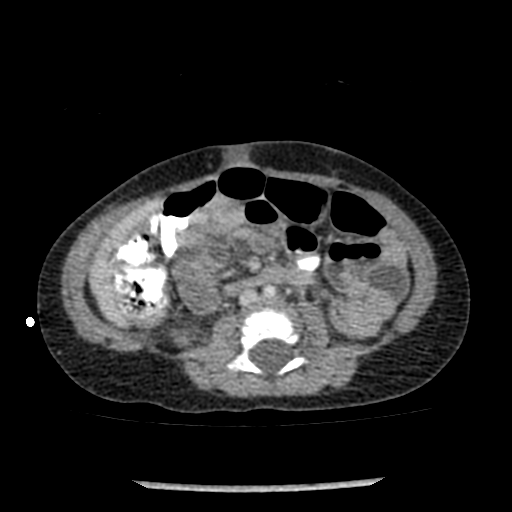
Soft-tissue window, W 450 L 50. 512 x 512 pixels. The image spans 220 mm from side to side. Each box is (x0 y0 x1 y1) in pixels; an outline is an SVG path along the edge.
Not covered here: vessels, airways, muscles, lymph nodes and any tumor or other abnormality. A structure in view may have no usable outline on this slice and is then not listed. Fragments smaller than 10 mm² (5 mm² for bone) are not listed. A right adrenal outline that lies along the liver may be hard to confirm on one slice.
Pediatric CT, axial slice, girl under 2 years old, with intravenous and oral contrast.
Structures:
Liver: outline M157 196L161 197L158 207L111 253L107 262L106 272L113 304L129 325L128 328H123L112 323L103 314L94 299L89 281L90 263L98 246L110 230L130 212Z; 4.7 cm². The large intestine is at outline M146 220L168 269L171 304L166 317L158 325L138 328L128 322L114 302L108 265L113 253Z; (328 299 346 331); 9.7 cm². Small intestine at outline M233 165L253 166L273 175L350 190L386 215L407 248L410 288L395 314L383 324L377 335L368 340L346 336L343 333L347 330L346 309L339 298L322 301L307 290L284 283L243 289L228 298L212 315L201 317L188 308L176 290L166 257L150 227L149 216L158 209L166 194L207 180Z; 53.8 cm². Right kidney: outline M197 324L201 325L200 330L197 336L188 346L184 348H179L173 344L169 336L170 329L176 327H191Z; 1.0 cm². Bones: outline M265 309L273 310L277 313H283L291 323V333L297 336L296 340L289 343L277 337L262 338L247 350L248 359L260 371L256 373L241 369H231L228 365L244 351L241 339L244 335L242 328L245 325V320L254 312H261Z; (279 357 304 373). Skin surface: outline M274 140L312 142L367 162L404 187L443 225L461 256L469 286L466 329L449 361L435 376L409 393L371 405L326 411L187 414L150 405L111 401L77 384L51 354L35 318L40 272L48 252L62 232L107 193L160 161L207 146Z.